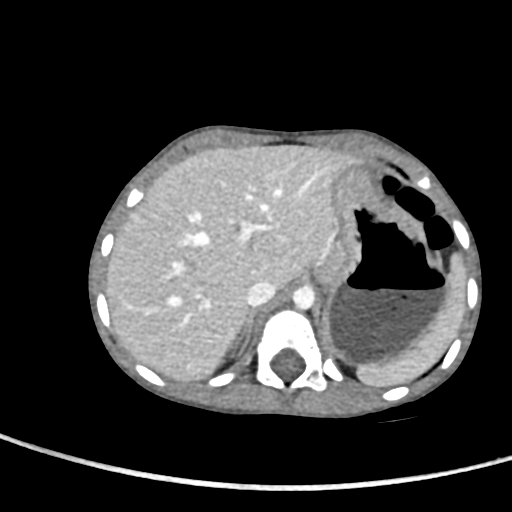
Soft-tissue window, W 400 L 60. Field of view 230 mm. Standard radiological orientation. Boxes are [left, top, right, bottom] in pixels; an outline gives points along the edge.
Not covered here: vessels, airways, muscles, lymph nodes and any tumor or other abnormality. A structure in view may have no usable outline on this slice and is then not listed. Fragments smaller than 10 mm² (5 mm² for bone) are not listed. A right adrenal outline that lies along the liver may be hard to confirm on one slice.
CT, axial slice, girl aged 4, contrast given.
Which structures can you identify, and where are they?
Spinal canal: [270, 348, 305, 381]
Liver: outline 246,146 321,147 357,154 363,161 342,171 331,184 332,229 321,254 287,284 275,290 262,291 257,296 241,327 219,351 215,366 208,375 196,381 171,379 136,360 123,346 112,326 105,291 112,250 143,195 167,169 197,152
Spleen: outline 455,253 461,255 465,269 465,301 461,322 446,349 426,370 411,379 381,387 364,383 357,374 359,368 382,365 399,358 420,343 434,328 448,301 452,273 451,259
Stomach: outline 355,166 362,166 370,172 379,195 416,228 448,279 445,303 427,333 400,355 364,365 337,357 328,346 321,323 330,285 348,256 334,202 333,185 341,174
Pancreas: outline 335,240 340,242 343,246 345,251 345,260 329,281 324,293 311,268 315,265 320,266 324,262 332,243
Large intestine: outline 383,171 395,174 424,192 434,201 438,210 449,222 453,230 455,236 453,245 436,252 430,248 416,224 381,193 378,180 380,173
Right adrenal gland: outline 253,307 255,307 257,311 253,318 253,328 249,341 239,356 237,352 232,357 232,349
Bones: [97, 294, 109, 326]; [101, 234, 113, 255]; [127, 189, 142, 206]; [136, 365, 163, 385]; [209, 373, 233, 386]; outline 287,310 301,314 309,322 320,353 321,364 323,365 327,359 330,359 342,377 339,381 322,371 321,375 326,383 322,390 316,390 310,386 293,388 292,383 304,372 306,363 297,350 289,346 280,349 269,361 270,369 282,381 283,387 266,385 258,379 258,345 262,340 266,324 273,316; [383, 387, 408, 400]; [417, 177, 429, 188]; [442, 339, 460, 368]; [453, 221, 469, 248]; [467, 278, 477, 307]
Skin surface: outline 218,125 270,130 365,130 399,145 432,172 471,233 481,272 481,303 472,339 458,366 441,384 405,405 360,417 316,420 286,415 229,416 160,397 139,385 118,366 98,334 90,308 88,270 98,231 124,186 161,149 191,130